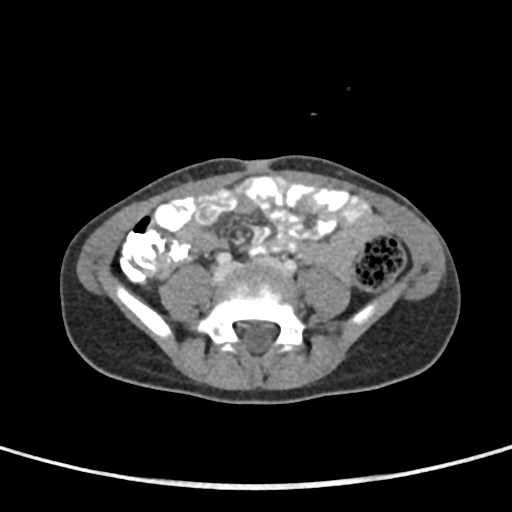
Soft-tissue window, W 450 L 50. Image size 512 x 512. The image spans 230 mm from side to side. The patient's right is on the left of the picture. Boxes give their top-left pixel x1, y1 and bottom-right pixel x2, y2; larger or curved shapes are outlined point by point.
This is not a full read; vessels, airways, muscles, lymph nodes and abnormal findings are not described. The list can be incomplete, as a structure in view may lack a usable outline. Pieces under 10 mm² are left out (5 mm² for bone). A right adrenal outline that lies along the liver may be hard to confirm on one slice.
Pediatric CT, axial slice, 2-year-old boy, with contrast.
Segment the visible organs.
- Small intestine: outline [264, 175, 359, 196, 388, 223, 393, 232, 377, 231, 360, 243, 351, 263, 349, 285, 323, 269, 305, 264, 293, 253, 250, 256, 247, 251, 253, 234, 240, 221, 266, 226, 268, 222, 264, 214, 259, 208, 252, 215, 223, 211, 212, 227, 227, 241, 229, 249, 211, 251, 181, 265, 165, 279, 156, 277, 167, 244, 167, 238, 152, 214, 157, 206, 168, 200, 231, 189, 249, 176]
- Large intestine: x1=120 y1=214 x2=165 y2=283; x1=352 y1=233 x2=406 y2=292
- Bones: outline [120, 289, 126, 291, 131, 296, 157, 314, 168, 327, 168, 333, 162, 336, 150, 329, 121, 300, 118, 295, 118, 291]; outline [263, 288, 267, 288, 277, 295, 281, 303, 291, 308, 302, 326, 299, 343, 289, 348, 284, 347, 278, 342, 280, 326, 276, 322, 266, 319, 236, 320, 232, 324, 235, 340, 223, 343, 216, 342, 208, 333, 199, 328, 200, 323, 220, 303, 238, 292, 245, 296, 256, 296]; x1=355 y1=307 x2=371 y2=321
- Skin surface: outline [288, 155, 329, 160, 387, 186, 411, 202, 440, 234, 457, 273, 460, 305, 454, 330, 437, 359, 420, 373, 384, 387, 280, 404, 226, 403, 143, 387, 112, 378, 85, 361, 68, 337, 60, 302, 62, 262, 77, 233, 107, 208, 180, 168, 218, 158, 255, 159]